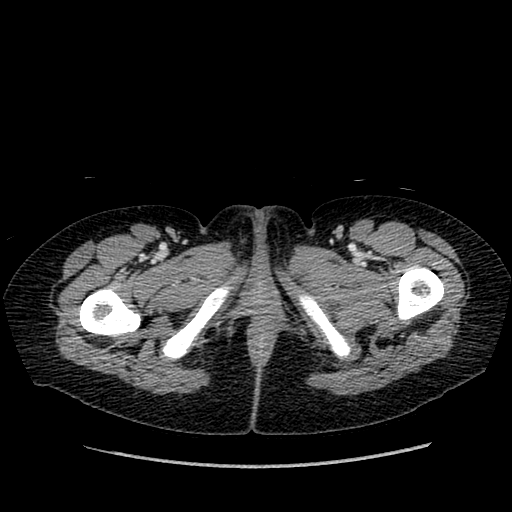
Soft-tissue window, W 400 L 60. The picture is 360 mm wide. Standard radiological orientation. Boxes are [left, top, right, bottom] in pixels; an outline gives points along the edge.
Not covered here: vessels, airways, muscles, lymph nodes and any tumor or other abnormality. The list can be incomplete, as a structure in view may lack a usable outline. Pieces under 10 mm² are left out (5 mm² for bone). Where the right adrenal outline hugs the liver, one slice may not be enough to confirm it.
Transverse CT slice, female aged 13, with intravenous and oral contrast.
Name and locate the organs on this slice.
[{"structure": "right proximal femur", "location": ["[80, 290, 139, 334]"], "area": "about 9.6 cm² on this slice"},
{"structure": "rectum", "location": ["[253, 336, 267, 360]"], "area": "about 1.3 cm² on this slice"},
{"structure": "left proximal femur", "location": ["[398, 269, 443, 319]"], "area": "about 8.4 cm² on this slice"},
{"structure": "other bones", "location": ["outline 217,288 226,289 227,293 222,298 223,300 218,308 195,335 190,345 186,348 185,352 176,358 166,355 163,351 163,348 166,345 167,341 192,320 206,298", "outline 306,297 312,299 317,304 322,312 325,314 328,321 343,338 343,340 349,347 349,350 346,355 339,355 334,351 325,333 313,318 308,314 301,302 301,299"]},
{"structure": "outer skin contour", "location": ["outline 367,194 404,196 447,212 476,232 510,273 510,295 487,363 475,377 441,397 394,419 355,429 310,435 195,435 149,427 109,415 42,387 30,375 12,332 4,292 20,265 40,245 70,224 105,210 144,204 172,206 201,220 234,205 278,205 309,216 331,200"]}]